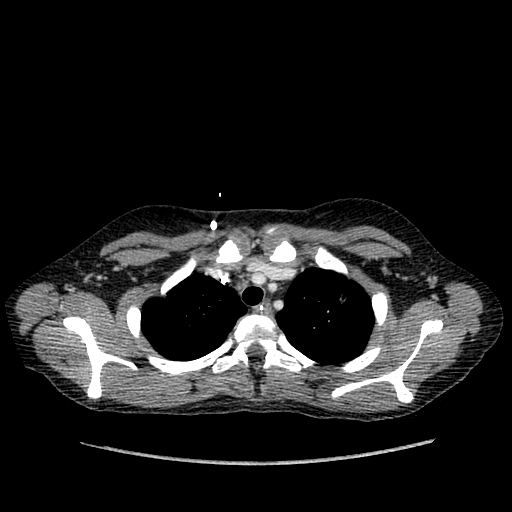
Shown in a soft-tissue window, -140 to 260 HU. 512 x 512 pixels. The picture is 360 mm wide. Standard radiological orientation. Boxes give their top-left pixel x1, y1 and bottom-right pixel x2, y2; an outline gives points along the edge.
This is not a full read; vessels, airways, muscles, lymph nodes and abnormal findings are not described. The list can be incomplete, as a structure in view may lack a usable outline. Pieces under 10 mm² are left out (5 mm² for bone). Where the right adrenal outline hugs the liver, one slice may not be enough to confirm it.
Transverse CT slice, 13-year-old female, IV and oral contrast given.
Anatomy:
- Right lung: outline [194, 274, 208, 276, 239, 296, 252, 286, 259, 288, 261, 299, 247, 306, 217, 347, 194, 359, 171, 359, 156, 350, 145, 336, 141, 325, 143, 307, 148, 300, 165, 298, 175, 286]
- Spinal canal: x1=246 y1=343 x2=265 y2=359
- Esophagus: x1=253 y1=301 x2=272 y2=313
- Left lung: outline [310, 268, 329, 270, 343, 276, 360, 287, 369, 299, 373, 314, 371, 330, 362, 350, 350, 359, 337, 363, 316, 361, 297, 349, 278, 324, 276, 316, 284, 307, 288, 289, 300, 274] with a hole [342, 292, 347, 299, 340, 304, 337, 300]
- Skeleton: outline [67, 317, 80, 317, 86, 321, 91, 329, 95, 344, 100, 352, 131, 362, 136, 368, 133, 369, 129, 365, 112, 360, 105, 362, 101, 366, 99, 379, 101, 394, 97, 397, 89, 396, 87, 389, 91, 381, 91, 364, 89, 361, 89, 356, 87, 354, 86, 344, 75, 331, 63, 324, 64, 319]; x1=126 y1=308 x2=140 y2=336; outline [254, 314, 266, 316, 274, 325, 271, 330, 268, 330, 256, 323, 251, 331, 245, 335, 248, 340, 251, 340, 244, 350, 247, 356, 247, 363, 238, 359, 236, 363, 227, 369, 214, 372, 212, 367, 217, 361, 216, 358, 211, 364, 198, 370, 170, 374, 156, 367, 150, 361, 150, 357, 159, 357, 169, 361, 189, 362, 207, 355, 230, 339, 232, 341, 231, 345, 218, 357, 223, 358, 225, 356, 231, 356, 239, 345, 234, 335, 238, 324, 246, 316]; outline [192, 259, 195, 264, 191, 272, 163, 293, 160, 290, 163, 284]; x1=216 y1=239 x2=242 y2=262; outline [281, 335, 284, 336, 291, 346, 311, 360, 311, 364, 306, 367, 303, 366, 298, 371, 290, 371, 288, 368, 273, 364, 264, 367, 265, 356, 267, 351, 260, 343, 260, 340, 270, 339, 276, 343]; x1=270 y1=240 x2=296 y2=262; outline [319, 248, 325, 250, 340, 261, 346, 267, 347, 271, 343, 272, 332, 268, 320, 266, 315, 259, 315, 256]; outline [428, 320, 441, 320, 442, 328, 439, 332, 432, 332, 424, 338, 418, 352, 404, 370, 402, 381, 412, 394, 411, 400, 407, 402, 401, 401, 396, 394, 397, 393, 394, 385, 386, 380, 374, 381, 362, 385, 336, 397, 332, 395, 332, 392, 336, 388, 367, 379, 379, 378, 397, 369, 414, 351, 420, 336, 419, 335, 421, 332, 421, 326, 425, 321]; outline [374, 348, 379, 348, 378, 353, 374, 359, 365, 367, 354, 372, 349, 372, 345, 369, 345, 367, 351, 361]; x1=372 y1=293 x2=387 y2=324
- Outer skin contour: outline [343, 198, 370, 199, 399, 212, 438, 252, 486, 285, 501, 307, 501, 326, 497, 337, 478, 363, 457, 384, 413, 413, 380, 421, 353, 421, 288, 412, 168, 415, 95, 411, 67, 398, 22, 358, 8, 318, 6, 306, 10, 295, 31, 275, 130, 210, 148, 205, 202, 210, 302, 209]